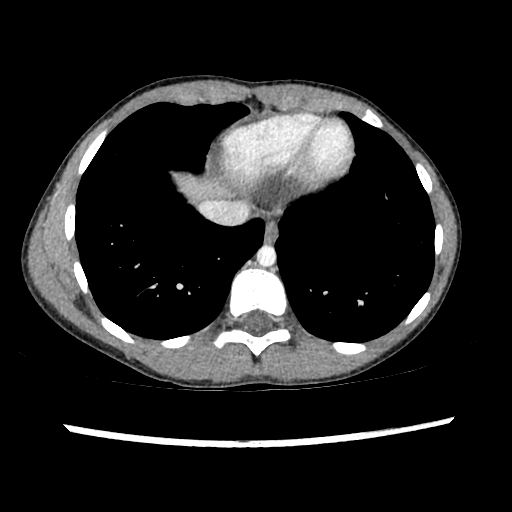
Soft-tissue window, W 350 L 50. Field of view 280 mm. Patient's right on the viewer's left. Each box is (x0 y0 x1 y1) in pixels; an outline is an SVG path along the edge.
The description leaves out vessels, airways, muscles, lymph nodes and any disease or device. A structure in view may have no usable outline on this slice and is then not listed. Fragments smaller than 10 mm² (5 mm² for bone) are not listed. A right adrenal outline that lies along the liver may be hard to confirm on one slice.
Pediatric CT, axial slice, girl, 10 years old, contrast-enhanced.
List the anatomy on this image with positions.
| Structure | Location |
|---|---|
| Right lung | outline M160 102L178 106H219L233 102L247 109L244 115L213 136L203 161L196 167H170L163 172L171 189L204 220L224 228L243 226L251 220L263 223L261 244L233 274L219 312L200 329L166 339L133 333L102 312L84 272L76 240V195L96 153L108 135L129 116Z with a hole M156 281L159 285L154 290H146L135 298L141 289Z; area 85.1 cm² |
| Liver | outline M172 172H183L209 178L228 187L235 194L229 198H203L195 204H192L173 178Z; area 3.5 cm² |
| Heart | outline M300 112L334 116L349 128L353 156L342 176L295 198L272 186L238 192L217 177L214 151L225 132L260 118Z; area 28.1 cm² |
| Vertebral canal | outline M254 309H260L267 312L276 321L275 327L258 337L250 334L240 326L241 318L247 312Z |
| Esophagus | (264 221 278 244) |
| Left lung | outline M346 113L384 132L405 153L427 195L433 217V270L427 288L396 325L364 341H333L319 337L300 322L288 298L276 250L279 224L288 212L349 175L356 157V140L344 116Z; area 70.1 cm² |
| Bone | (64 205 75 239); (73 262 87 291); outline M104 131L105 134L99 147L85 169L80 173L78 171L79 164L86 150L92 142Z; (102 318 133 342); (162 336 188 348); outline M279 329L287 330L289 337L283 341L272 342L258 354H255L242 342L227 341L220 347H218L214 343L222 333L230 332L233 330H240L255 337H261L271 331Z; outline M250 269L264 270L273 274L278 279L282 286L285 299V308L281 314L276 315L258 307L237 316L231 312L230 301L233 283L239 274L244 270Z; (333 342 365 354); (362 110 381 126); (406 293 429 323); (416 164 432 192); (434 225 443 253) |
| Body surface (skin) | outline M190 75H216L241 80H308L345 88L378 107L431 160L457 208L461 230L459 256L437 311L404 347L363 373L329 383L187 389L142 375L87 345L60 327L39 306L22 272V245L32 215L60 164L80 137L125 97L148 84Z |